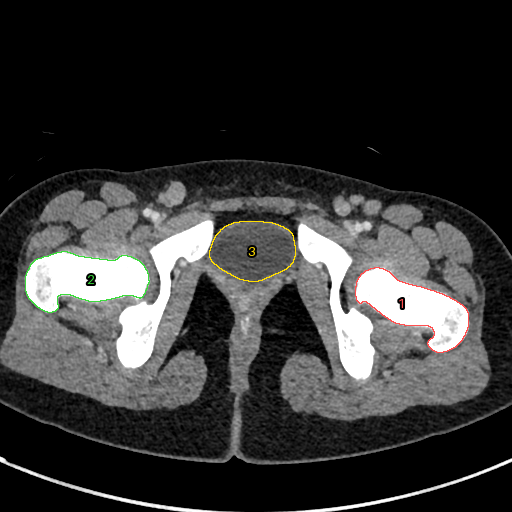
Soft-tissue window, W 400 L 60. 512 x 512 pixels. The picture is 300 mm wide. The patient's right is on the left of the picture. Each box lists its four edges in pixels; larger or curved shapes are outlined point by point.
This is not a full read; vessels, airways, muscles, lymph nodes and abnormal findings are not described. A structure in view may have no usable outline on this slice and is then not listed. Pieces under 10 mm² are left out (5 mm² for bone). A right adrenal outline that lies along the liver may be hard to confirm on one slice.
Transverse CT slice, female, 12 years old, with contrast.
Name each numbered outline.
1: left proximal femur
2: right proximal femur
3: urinary bladder
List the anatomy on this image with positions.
- Right proximal femur: outline (61, 251) (108, 260) (121, 255) (131, 256) (139, 260) (147, 270) (149, 282) (145, 293) (140, 298) (123, 295) (100, 301) (61, 294) (57, 297) (58, 308) (52, 312) (44, 311) (28, 298) (25, 275) (35, 259)
- Urinary bladder: outline (239, 221) (272, 222) (288, 229) (293, 235) (295, 245) (295, 256) (290, 266) (262, 280) (248, 281) (239, 279) (214, 264) (209, 257) (209, 250) (215, 235) (224, 226)
- Left proximal femur: outline (374, 267) (389, 271) (400, 281) (434, 290) (462, 304) (468, 312) (468, 327) (462, 340) (447, 351) (436, 352) (427, 344) (434, 334) (431, 327) (395, 323) (365, 301) (359, 303) (355, 296) (356, 281) (361, 273)
- Other bones: outline (206, 220) (212, 223) (212, 237) (206, 252) (192, 262) (180, 256) (169, 272) (170, 294) (149, 357) (137, 367) (124, 366) (116, 348) (116, 342) (122, 332) (119, 316) (127, 307) (142, 301) (148, 305) (152, 304) (160, 292) (160, 275) (150, 250) (165, 239); outline (300, 224) (335, 242) (351, 259) (339, 285) (338, 294) (344, 313) (354, 308) (372, 325) (369, 342) (374, 349) (373, 362) (369, 375) (364, 379) (350, 375) (341, 362) (329, 303) (331, 276) (323, 262) (318, 261) (318, 266) (303, 256) (298, 246)
- Skin surface: outline (222, 159) (298, 164) (387, 188) (422, 192) (458, 204) (484, 221) (511, 253) (510, 409) (455, 433) (369, 455) (317, 463) (255, 465) (238, 460) (194, 463) (125, 451) (36, 423) (2, 408) (1, 209) (35, 184) (71, 170) (103, 168) (131, 171)